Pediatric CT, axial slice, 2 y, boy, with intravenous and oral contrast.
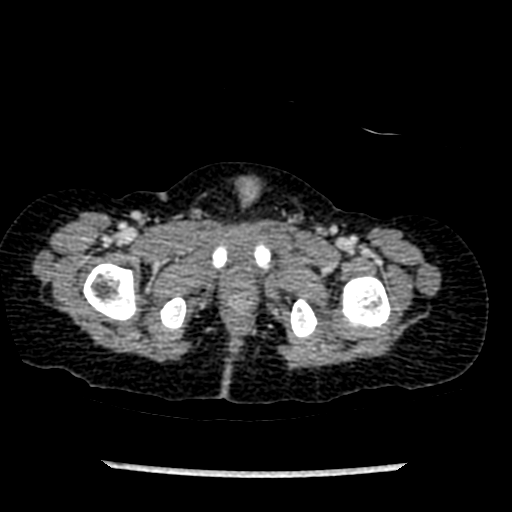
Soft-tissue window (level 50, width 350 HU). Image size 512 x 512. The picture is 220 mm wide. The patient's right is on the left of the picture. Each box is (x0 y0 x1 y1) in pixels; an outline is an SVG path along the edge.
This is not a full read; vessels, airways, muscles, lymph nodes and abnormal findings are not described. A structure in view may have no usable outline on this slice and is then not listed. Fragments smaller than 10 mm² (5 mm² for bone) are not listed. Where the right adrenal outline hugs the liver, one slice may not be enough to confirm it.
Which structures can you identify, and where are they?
Rectum: (225 290 257 310). Prostate at (229 267 252 289). The right proximal femur is at (82 262 135 321). Left proximal femur at (342 276 389 326). Other bones at (160 297 185 328); (213 247 226 267); (254 245 269 266); (291 299 316 336). Skin surface: outline M232 161L254 162L289 172L349 210L372 215L418 214L438 220L456 232L478 261L488 297L486 332L471 365L456 378L428 388L374 389L323 403L247 405L217 400H165L103 389L67 373L38 367L23 356L1 303L4 299L0 240L1 231L26 206L46 194L71 188L111 194L156 190L203 166Z.